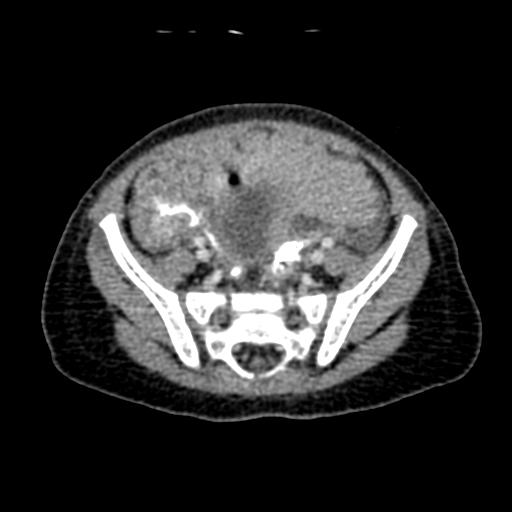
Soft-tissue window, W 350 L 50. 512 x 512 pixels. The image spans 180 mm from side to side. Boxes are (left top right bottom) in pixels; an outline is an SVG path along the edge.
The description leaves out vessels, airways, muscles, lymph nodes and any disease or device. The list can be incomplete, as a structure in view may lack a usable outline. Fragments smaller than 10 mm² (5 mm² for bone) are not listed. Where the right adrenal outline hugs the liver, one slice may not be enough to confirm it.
CT, axial slice, boy, younger than 2 years, with intravenous and oral contrast.
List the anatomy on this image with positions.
| Label | Position |
|---|---|
| Small intestine | outline M255 128L280 131L322 143L327 150L358 159L372 172L388 207L383 233L372 251L351 247L330 235L321 223L302 215L287 216L275 186L269 181L257 180L228 192L216 213V228L226 253L247 268L243 274L233 278L226 270L215 268L212 249L204 235H197L184 246L176 245L179 224L168 203H132L136 178L151 162L185 146L236 137Z; 23.0 cm² |
| Large intestine | (131 203 178 251); outline M315 226L321 227L324 234L315 244L309 247L298 271L288 278L265 277L262 269L270 251L289 235L304 228Z; 4.5 cm² |
| Urinary bladder | outline M260 182L269 183L274 187L282 201L283 216L292 222V228L269 250L260 265L251 266L235 259L229 253L218 230V216L228 195L238 188Z; 5.5 cm² |
| Bones | outline M109 214L115 216L119 233L140 267L155 282L177 296L184 321L195 344L197 365H188L181 359L160 313L117 262L106 233L100 225V222Z; (186 292 225 324); outline M262 293L279 296L282 306L272 313L281 319L287 330L297 334L310 328L314 337L302 357L294 355L285 362L287 352L280 343L271 341L259 343L250 340L236 342L232 345L230 354L242 370L252 374L251 377L242 376L226 361L212 356L206 345L205 332L208 330L214 333L224 332L243 313L232 307V294Z; (297 294 326 323); outline M405 215L412 217L416 226L397 265L358 310L334 356L327 363L320 364L318 352L338 294L351 290L373 269L391 245Z |
| Skin surface | outline M244 101L292 102L325 110L367 134L416 177L451 231L479 312L481 342L475 360L465 373L449 383L405 399L345 415L316 419L211 421L112 397L77 383L60 371L44 338L41 302L52 256L72 211L86 189L113 158L153 128L194 110Z |